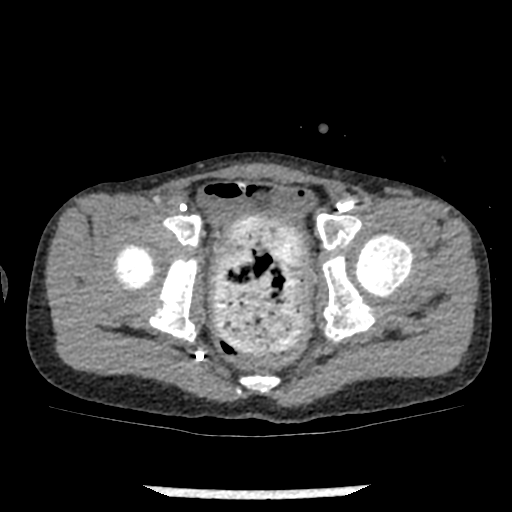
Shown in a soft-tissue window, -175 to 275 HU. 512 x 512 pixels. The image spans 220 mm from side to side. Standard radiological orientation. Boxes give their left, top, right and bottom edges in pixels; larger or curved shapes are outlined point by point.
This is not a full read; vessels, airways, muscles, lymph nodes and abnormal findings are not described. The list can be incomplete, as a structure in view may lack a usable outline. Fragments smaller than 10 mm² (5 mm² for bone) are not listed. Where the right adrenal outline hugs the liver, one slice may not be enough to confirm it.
Pediatric CT, axial slice, male aged 6, contrast-enhanced.
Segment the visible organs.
Head of the right femur at outline (128, 245) (137, 245) (143, 248) (150, 255) (153, 261) (153, 273) (151, 278) (145, 285) (137, 289) (126, 289) (123, 287) (116, 278) (113, 270) (113, 264) (116, 256) (122, 248). Bladder: outline (230, 180) (266, 181) (306, 188) (315, 194) (317, 203) (307, 214) (293, 217) (242, 212) (219, 220) (208, 218) (198, 205) (199, 189) (209, 182). Rectum at outline (248, 214) (299, 222) (309, 238) (313, 309) (308, 342) (293, 362) (274, 369) (253, 370) (230, 363) (217, 352) (209, 332) (207, 277) (212, 250) (222, 227) (230, 220). Head of the left femur: outline (378, 235) (391, 236) (402, 241) (410, 250) (412, 256) (411, 267) (407, 276) (391, 294) (384, 297) (366, 289) (357, 276) (357, 263) (362, 248) (370, 239). Remaining bones at outline (178, 259) (186, 262) (193, 259) (196, 262) (187, 317) (194, 325) (195, 336) (192, 341) (162, 331) (149, 322) (150, 318) (157, 313) (157, 309) (163, 306) (164, 302) (160, 299) (161, 290) (171, 265); outline (180, 215) (196, 215) (200, 219) (201, 223) (198, 234) (198, 240) (195, 246) (189, 244) (183, 245) (178, 240) (176, 235) (163, 223) (167, 218) (172, 218) (174, 216); left=240, top=376, right=279, bottom=391; outline (322, 213) (339, 216) (352, 216) (360, 221) (361, 226) (347, 244) (341, 246) (343, 244) (342, 241) (333, 249) (328, 250) (324, 247) (323, 240) (317, 228) (317, 217); outline (337, 256) (343, 256) (346, 277) (362, 298) (362, 302) (371, 309) (370, 313) (374, 321) (366, 330) (355, 332) (335, 341) (325, 332) (328, 322) (324, 316) (324, 310) (328, 305) (329, 290) (322, 268) (327, 261). Body surface (skin): outline (241, 152) (287, 154) (403, 182) (434, 194) (458, 210) (481, 239) (491, 282) (491, 334) (487, 354) (477, 374) (464, 387) (434, 401) (290, 425) (244, 418) (169, 417) (130, 411) (81, 399) (51, 383) (39, 371) (30, 354) (26, 338) (26, 299) (36, 251) (52, 217) (72, 197) (93, 186).